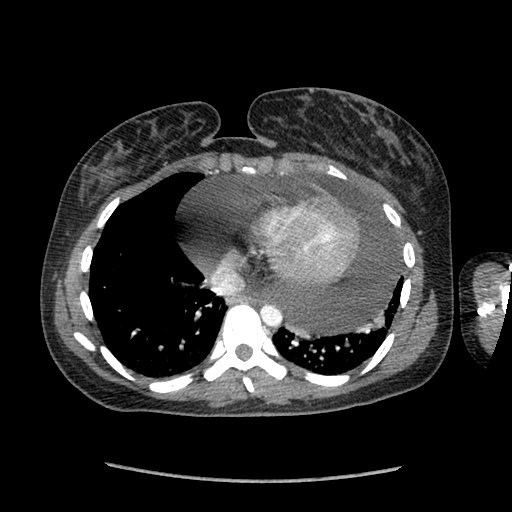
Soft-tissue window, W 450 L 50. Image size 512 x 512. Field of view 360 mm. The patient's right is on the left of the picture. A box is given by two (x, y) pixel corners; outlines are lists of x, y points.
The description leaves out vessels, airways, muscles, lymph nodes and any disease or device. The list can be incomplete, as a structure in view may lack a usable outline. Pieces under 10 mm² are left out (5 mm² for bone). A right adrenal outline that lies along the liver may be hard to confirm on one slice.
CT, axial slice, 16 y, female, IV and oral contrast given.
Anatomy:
| Structure | Location |
|---|---|
| Right breast | outline (183, 102) (205, 102) (213, 106) (220, 116) (217, 132) (195, 152) (164, 165) (139, 181) (116, 189) (87, 220) (78, 224) (66, 222) (60, 211) (62, 192) (85, 153) (126, 120) (153, 108); 45.3 cm² |
| Right lung | outline (184, 172) (200, 174) (201, 178) (177, 203) (173, 213) (173, 239) (202, 278) (194, 282) (172, 274) (168, 280) (179, 291) (186, 288) (209, 291) (221, 301) (218, 308) (224, 307) (224, 311) (213, 343) (202, 359) (196, 363) (190, 361) (177, 369) (169, 364) (162, 372) (152, 370) (145, 373) (121, 361) (104, 339) (90, 299) (92, 258) (107, 221) (121, 204) (166, 178) with a hole (155, 250) (159, 260) (156, 271) (158, 287) (153, 292) (146, 280) with a hole (209, 301) (212, 307) (202, 312) (200, 334) (195, 336) (193, 312) with a hole (138, 325) (141, 330) (130, 339) (129, 333) with a hole (182, 337) (186, 344) (184, 351) (180, 352) (177, 344) with a hole (160, 343) (164, 345) (161, 352) (156, 348); 81.0 cm² |
| Esophagus | (226, 294)-(244, 305) |
| Spinal canal | (236, 344)-(251, 359) |
| Heart | outline (298, 193) (324, 193) (337, 198) (352, 212) (359, 229) (359, 249) (349, 270) (333, 285) (316, 291) (294, 291) (268, 283) (251, 268) (240, 241) (246, 222) (261, 206) (276, 198); 46.6 cm² |
| Left breast | outline (294, 87) (350, 92) (377, 102) (403, 118) (425, 140) (441, 166) (448, 192) (445, 205) (433, 213) (418, 211) (388, 187) (353, 167) (322, 155) (278, 149) (261, 141) (248, 124) (251, 104) (266, 92); 66.2 cm² |
| Left lung | outline (395, 290) (399, 294) (399, 304) (384, 339) (370, 357) (353, 369) (336, 374) (311, 371) (284, 358) (273, 342) (273, 335) (280, 328) (288, 330) (301, 339) (350, 332) (366, 334) (384, 325) (384, 313); 19.2 cm² |
| Bones | (74, 332)-(94, 350); (79, 246)-(92, 271); (79, 292)-(92, 319); outline (116, 198) (119, 200) (117, 205) (102, 226) (99, 227) (97, 225) (97, 221) (99, 219) (100, 214) (106, 206); outline (102, 346) (110, 352) (133, 379) (128, 379) (109, 364) (101, 352); (150, 375)-(190, 393); outline (242, 303) (247, 304) (255, 312) (260, 323) (265, 327) (265, 333) (277, 353) (276, 355) (269, 353) (266, 355) (286, 370) (285, 375) (280, 380) (267, 375) (263, 368) (255, 365) (245, 370) (232, 366) (211, 381) (204, 377) (205, 372) (218, 359) (211, 356) (217, 342) (222, 339) (227, 313) with a hole (241, 343) (247, 344) (252, 351) (252, 354) (244, 361) (235, 352); (242, 167)-(255, 173); (243, 377)-(254, 392); (307, 373)-(348, 387); (328, 166)-(345, 178); outline (390, 334) (393, 334) (394, 336) (392, 344) (388, 351) (372, 368) (363, 373) (362, 371) (371, 361) (379, 347); outline (384, 204) (387, 204) (399, 216) (400, 223) (398, 226) (392, 223) (387, 217) (383, 208); (400, 279)-(410, 307); (403, 243)-(415, 267); (503, 287)-(509, 294) |
| Skin surface | outline (300, 87) (332, 88) (374, 100) (406, 120) (426, 140) (447, 182) (451, 208) (451, 255) (457, 265) (487, 252) (511, 254) (510, 300) (490, 355) (484, 361) (475, 359) (457, 336) (434, 374) (418, 387) (373, 403) (307, 415) (194, 417) (153, 411) (119, 411) (90, 399) (63, 375) (54, 362) (46, 345) (40, 316) (44, 255) (62, 191) (78, 161) (98, 139) (125, 120) (153, 108) (180, 102) (210, 103) (220, 113) (221, 130) (228, 136) (240, 136) (248, 128) (249, 109) (260, 95) |